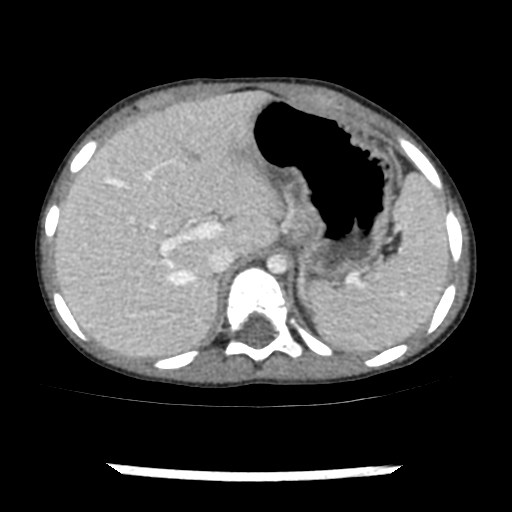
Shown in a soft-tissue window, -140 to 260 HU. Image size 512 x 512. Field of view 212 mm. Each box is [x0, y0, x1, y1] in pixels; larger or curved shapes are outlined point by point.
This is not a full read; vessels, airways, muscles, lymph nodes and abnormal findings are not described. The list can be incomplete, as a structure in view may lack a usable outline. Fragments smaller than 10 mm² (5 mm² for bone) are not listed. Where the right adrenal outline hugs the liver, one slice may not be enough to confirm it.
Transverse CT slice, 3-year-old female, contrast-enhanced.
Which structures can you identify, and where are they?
[{"structure": "liver", "location": ["outline 254,90 270,95 252,116 248,144 284,205 277,239 240,257 218,276 212,290 209,330 192,348 171,355 142,358 116,352 98,343 82,328 68,307 56,273 58,223 77,176 112,136 151,112 187,100"]},
{"structure": "right adrenal gland", "location": ["[213, 276, 221, 321]"]},
{"structure": "spinal canal", "location": ["outline 254,313 261,313 265,315 272,322 278,331 277,336 273,340 265,346 258,349 250,347 239,340 236,336 238,330 245,320 251,314"]},
{"structure": "stomach", "location": ["outline 269,100 294,102 347,122 392,162 393,188 381,249 373,258 339,277 323,275 310,267 305,250 317,231 316,221 304,205 296,179 268,164 254,142 254,117"]},
{"structure": "pancreas", "location": ["outline 296,208 300,208 305,211 315,223 315,231 307,245 302,249 296,247 290,241 288,236 290,219 294,209"]},
{"structure": "left adrenal gland", "location": ["[297, 255, 309, 310]"]},
{"structure": "spleen", "location": ["outline 410,172 419,172 425,177 443,209 449,254 443,292 425,323 405,340 373,351 340,350 326,342 318,332 311,311 309,282 323,279 354,287 371,269 398,251 403,235 393,210"]},
{"structure": "skeleton", "location": ["[45, 206, 59, 236]", "outline 55,294 59,294 65,302 78,328 83,334 85,338 84,339 77,335 62,319 54,302", "[70, 142, 95, 172]", "[156, 351, 196, 368]", "outline 252,268 269,274 278,284 286,309 284,322 291,339 301,350 299,355 294,357 285,351 275,349 264,358 256,360 243,352 226,353 227,347 232,342 240,342 259,350 279,335 272,320 256,310 250,312 236,329 232,329 227,314 230,292 236,279", "[298, 328, 331, 355]", "[366, 345, 406, 366]", "outline 401,140 409,142 423,154 437,174 440,183 439,187 434,185 425,176 406,153 401,145", "[428, 285, 455, 332]", "[445, 212, 462, 260]"]},
{"structure": "outer skin contour", "location": ["outline 248,76 310,78 347,88 408,126 429,147 451,177 473,229 476,247 474,288 468,307 454,330 420,359 386,373 343,383 193,388 140,380 110,370 80,352 54,322 42,297 36,273 36,228 48,187 75,141 111,106 141,90 184,79"]}]